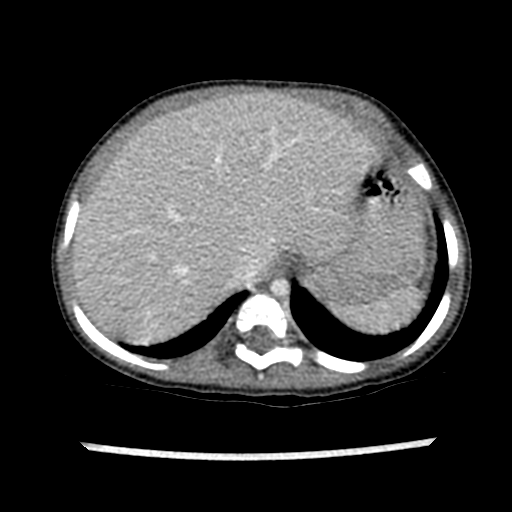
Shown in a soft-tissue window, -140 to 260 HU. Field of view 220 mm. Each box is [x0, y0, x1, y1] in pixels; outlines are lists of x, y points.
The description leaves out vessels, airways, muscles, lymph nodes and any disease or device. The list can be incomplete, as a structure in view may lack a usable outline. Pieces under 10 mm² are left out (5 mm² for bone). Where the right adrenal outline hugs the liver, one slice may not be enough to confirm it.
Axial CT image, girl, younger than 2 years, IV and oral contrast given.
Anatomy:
Vertebral canal: [248, 325, 273, 353]
Right lung: outline 236,294 242,295 239,302 215,335 200,347 182,355 172,357 145,355 134,349 137,347 149,347 162,344 177,338 204,321 220,305
Left lung: outline 439,228 445,241 447,278 435,310 413,340 392,353 359,360 333,355 307,337 292,314 292,293 298,288 305,290 335,320 358,334 387,336 408,328 421,314 432,292 436,269 441,260
Esophagus: [256, 255, 305, 283]
Liver: outline 242,94 276,94 321,105 340,115 371,140 375,160 362,182 345,248 334,257 321,261 305,259 294,253 282,253 269,259 227,281 221,298 210,312 194,325 169,337 151,343 128,342 115,337 96,323 78,283 77,235 84,208 112,161 144,127 201,102
Spleen: outline 403,284 417,286 425,293 427,298 414,320 402,329 381,334 362,333 344,324 325,307 327,305 375,302
Stomach: outline 381,167 397,171 413,187 423,208 423,267 415,282 404,283 375,299 327,305 309,287 307,269 329,261 345,250 360,190 370,173
Bone: [64, 202, 79, 245]; outline 75,306 77,306 90,323 111,342 129,354 136,356 145,362 152,364 163,364 166,367 164,369 152,369 144,367 126,361 102,348 92,340 81,327 74,310; outline 239,344 242,344 247,350 252,351 260,356 276,348 297,348 302,352 301,361 297,365 294,365 290,361 277,361 259,369 237,355 236,349; [237, 294, 287, 336]; [318, 353, 363, 373]; outline 444,296 447,296 449,298 449,304 447,312 442,322 424,343 411,353 405,355 404,353 416,343 432,319; [408, 164, 431, 188]; [444, 221, 458, 264]
Body surface (skin): outline 224,78 299,80 358,90 392,110 435,161 463,220 471,258 471,277 457,328 443,348 424,365 394,381 325,397 214,395 164,389 119,373 91,355 71,333 56,297 50,254 60,204 78,165 96,141 142,100 183,84